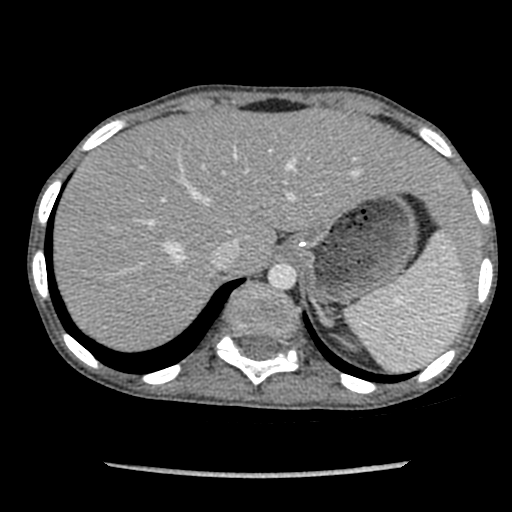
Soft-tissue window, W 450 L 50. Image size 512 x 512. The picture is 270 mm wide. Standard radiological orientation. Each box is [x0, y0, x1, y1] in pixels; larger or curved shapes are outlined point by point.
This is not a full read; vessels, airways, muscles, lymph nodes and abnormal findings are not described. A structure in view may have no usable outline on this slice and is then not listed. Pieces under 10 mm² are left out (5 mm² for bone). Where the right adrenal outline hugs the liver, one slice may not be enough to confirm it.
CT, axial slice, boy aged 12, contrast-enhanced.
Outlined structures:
| Label | Position |
|---|---|
| Right lung | outline 50,220 52,220 51,269 65,311 84,336 108,350 122,354 139,354 171,342 194,323 219,288 233,280 239,283 229,292 223,306 203,336 184,357 154,371 145,373 121,371 103,363 74,338 64,328 56,312 48,285 44,251 |
| Liver | outline 316,107 338,108 371,118 420,142 452,165 469,193 481,236 474,300 468,298 464,268 449,231 438,225 413,195 375,191 346,203 311,229 281,230 269,256 260,266 222,276 192,320 159,345 142,350 116,349 96,341 79,327 56,278 54,222 70,179 93,151 140,124 174,115 218,108 278,113 |
| Vertebral canal | outline 254,334 265,334 274,340 274,351 270,356 265,359 255,359 246,353 246,341 250,336 |
| Stomach | outline 376,193 399,197 413,212 416,239 408,262 395,276 365,293 336,303 321,301 312,290 305,264 289,253 288,239 316,228 359,198 |
| Left lung | outline 308,323 315,335 324,346 344,362 360,370 370,372 372,374 380,374 383,376 403,375 405,377 397,381 371,381 368,379 363,379 361,377 357,377 355,375 352,375 339,369 334,366 322,354 322,352 318,348 313,339 |
| Left adrenal | outline 309,292 312,293 319,306 333,313 334,323 332,326 325,326 321,322 309,300 |
| Left kidney | [337, 334, 362, 353] |
| Spleen | outline 438,229 446,231 451,238 463,272 466,286 463,323 450,345 429,363 410,371 386,371 350,330 343,310 403,274 |
| Bone | outline 38,252 40,252 43,255 45,264 47,293 44,297 36,287 32,269 34,256; outline 56,181 60,183 59,190 46,220 44,222 41,222 38,216 41,200 47,189; outline 65,334 71,337 89,352 97,363 96,367 88,365 81,360 66,345 64,341; outline 115,121 122,122 122,126 116,132 100,144 90,149 83,148 86,141 94,133 105,125; outline 175,365 179,366 179,371 172,379 166,382 160,384 151,384 143,379 144,376 148,374; outline 226,336 232,341 233,345 241,356 255,361 270,360 276,358 279,354 282,354 284,357 286,357 288,353 293,350 296,355 295,363 297,367 290,371 277,371 271,373 260,382 255,384 239,367 227,362 218,354 217,345; outline 342,374 346,374 369,382 374,386 374,389 367,393 359,393 352,391 342,383; outline 451,350 454,353 451,361 439,373 427,380 419,381 419,376 434,360; outline 423,128 437,134 445,142 451,154 449,156 444,155 427,142 420,134; outline 474,189 479,192 487,206 489,216 487,223 482,223 475,211 472,200 472,191; outline 485,259 487,259 492,266 492,277 487,295 483,301 480,301 478,299 478,280 481,264 |
| Body surface (skin) | outline 205,84 361,88 385,96 421,116 452,143 481,184 491,206 497,240 497,281 491,305 473,346 442,384 409,401 379,409 256,409 131,395 87,377 60,354 43,322 28,275 33,216 44,185 77,144 105,119 171,92 |